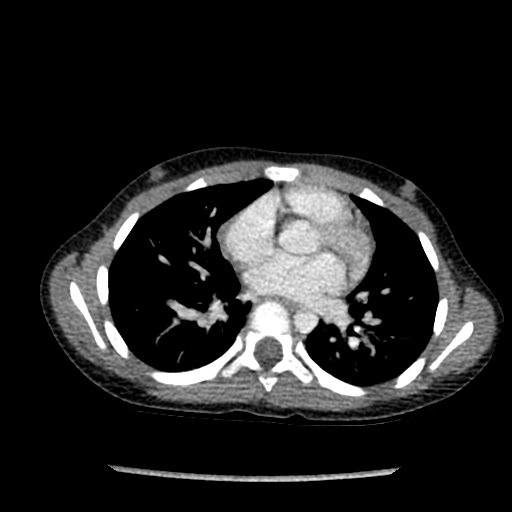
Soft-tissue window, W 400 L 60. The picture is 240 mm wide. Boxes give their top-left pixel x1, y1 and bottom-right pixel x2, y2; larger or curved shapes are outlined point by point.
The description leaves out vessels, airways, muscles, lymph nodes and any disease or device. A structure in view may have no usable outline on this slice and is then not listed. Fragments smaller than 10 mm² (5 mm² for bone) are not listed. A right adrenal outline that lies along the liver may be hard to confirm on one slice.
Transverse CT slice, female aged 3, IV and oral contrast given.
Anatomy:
Right lung: outline [257, 179, 268, 180, 270, 187, 224, 221, 215, 232, 220, 253, 239, 283, 235, 297, 247, 308, 243, 324, 232, 343, 210, 361, 176, 370, 160, 369, 142, 360, 124, 340, 110, 307, 108, 276, 118, 250, 138, 220, 170, 198, 219, 184] with a hole [208, 227, 212, 231, 212, 244, 206, 249, 199, 240] with a hole [191, 260, 210, 273, 205, 280, 189, 266] with a hole [214, 295, 227, 303, 229, 317, 226, 322, 215, 324, 208, 331, 193, 322, 171, 325, 174, 312, 165, 303, 168, 299, 176, 299, 203, 311]
Heart: outline [292, 185, 324, 186, 340, 193, 361, 214, 371, 232, 373, 251, 365, 273, 354, 287, 333, 301, 310, 304, 288, 296, 259, 293, 226, 251, 223, 235, 238, 215, 264, 194]
Vertebral canal: outline [268, 337, 277, 340, 282, 349, 281, 359, 277, 363, 269, 366, 259, 363, 254, 354, 254, 347, 256, 344, 260, 340]
Esophagus: x1=278 y1=298 x2=300 y2=314
Left lung: outline [354, 198, 389, 211, 415, 234, 431, 266, 437, 288, 431, 334, 423, 349, 398, 374, 374, 382, 340, 379, 316, 362, 306, 345, 308, 336, 321, 323, 337, 330, 329, 337, 330, 343, 340, 340, 352, 351, 364, 348, 371, 356, 376, 353, 373, 341, 378, 338, 374, 328, 382, 320, 370, 309, 358, 321, 350, 312, 353, 301, 366, 304, 369, 299, 370, 292, 359, 286, 370, 269, 377, 247, 370, 221]
Bone: outline [72, 282, 77, 286, 80, 291, 83, 301, 86, 305, 87, 311, 95, 326, 95, 329, 104, 344, 104, 347, 102, 348, 96, 342, 88, 322, 71, 298, 70, 284]; x1=96 y1=267 x2=107 y2=303; x1=105 y1=322 x2=126 y2=357; x1=113 y1=214 x2=137 y2=248; outline [238, 336, 241, 339, 241, 348, 224, 363, 215, 376, 211, 379, 205, 379, 199, 382, 186, 385, 175, 385, 161, 382, 154, 376, 156, 373, 187, 372, 206, 366, 222, 356, 234, 344]; x1=188 y1=178 x2=206 y2=189; outline [268, 302, 279, 305, 284, 312, 285, 319, 288, 321, 287, 329, 283, 333, 291, 337, 292, 355, 311, 375, 311, 379, 308, 382, 305, 383, 302, 381, 290, 369, 282, 371, 273, 370, 275, 365, 282, 360, 283, 350, 281, 343, 275, 337, 269, 335, 263, 336, 255, 343, 252, 353, 258, 364, 256, 368, 240, 364, 229, 375, 223, 375, 222, 372, 245, 351, 246, 336, 251, 331, 258, 331, 253, 327, 252, 323, 254, 313, 258, 307]; x1=260 y1=377 x2=276 y2=390; x1=266 y1=167 x2=298 y2=181; outline [300, 342, 308, 356, 322, 370, 334, 378, 360, 389, 362, 392, 359, 395, 350, 396, 335, 392, 321, 385, 313, 370, 296, 351, 296, 346]; x1=360 y1=188 x2=382 y2=204; x1=396 y1=359 x2=423 y2=387; x1=419 y1=233 x2=438 y2=268; outline [469, 321, 472, 323, 473, 327, 470, 335, 453, 348, 434, 369, 431, 369, 430, 366, 450, 344, 456, 334]; x1=434 y1=299 x2=447 y2=334
Body surface (skin): outline [220, 146, 352, 156, 383, 166, 422, 190, 444, 217, 465, 257, 490, 289, 500, 308, 497, 338, 478, 374, 459, 391, 437, 403, 401, 415, 363, 421, 316, 421, 156, 409, 118, 399, 90, 381, 64, 353, 44, 316, 40, 285, 50, 258, 120, 190, 146, 170, 188, 152]